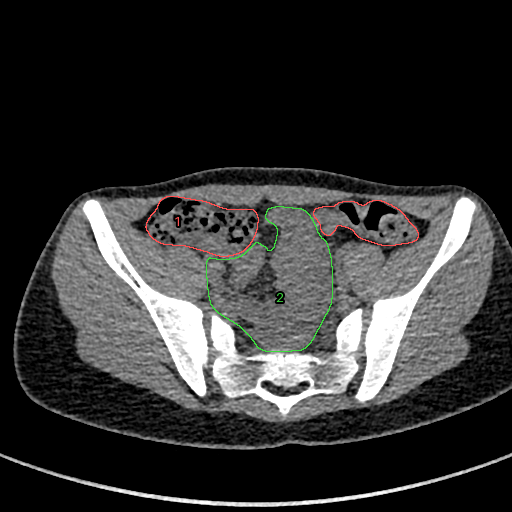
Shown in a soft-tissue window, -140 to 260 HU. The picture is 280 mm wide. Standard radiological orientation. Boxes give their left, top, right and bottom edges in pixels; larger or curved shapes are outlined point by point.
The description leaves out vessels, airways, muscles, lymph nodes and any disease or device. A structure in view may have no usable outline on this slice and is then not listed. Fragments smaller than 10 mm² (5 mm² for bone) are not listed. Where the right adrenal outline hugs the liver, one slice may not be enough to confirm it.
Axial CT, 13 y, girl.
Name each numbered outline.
1: large intestine
2: small intestine
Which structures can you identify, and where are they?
[{"structure": "large intestine", "location": ["outline (166, 196) (202, 200) (227, 209) (253, 209) (258, 217) (255, 235) (243, 251) (228, 256) (219, 256) (184, 245) (160, 243) (149, 235) (145, 226) (159, 201)", "outline (372, 200) (381, 200) (399, 209) (416, 228) (417, 239) (408, 243) (381, 245) (362, 239) (351, 229) (340, 225) (330, 235) (326, 235) (321, 231) (320, 225) (313, 215) (314, 209) (318, 207) (333, 206) (342, 201) (354, 201) (363, 205)"]},
{"structure": "small intestine", "location": ["outline (275, 206) (305, 210) (326, 241) (331, 257) (331, 304) (313, 339) (301, 350) (265, 351) (258, 348) (238, 325) (212, 307) (208, 296) (206, 261) (209, 257) (234, 258) (255, 242) (268, 250) (274, 246) (277, 229) (265, 214) (268, 208)"]},
{"structure": "bones", "location": ["outline (88, 200) (99, 203) (120, 248) (148, 286) (168, 297) (190, 302) (201, 310) (201, 323) (207, 342) (207, 359) (202, 365) (205, 383) (203, 395) (199, 395) (181, 376) (141, 298) (104, 259) (83, 210)", "outline (357, 309) (362, 311) (360, 339) (357, 348) (346, 355) (353, 356) (357, 370) (339, 391) (306, 396) (283, 414) (275, 403) (255, 393) (227, 395) (225, 387) (214, 376) (213, 365) (222, 352) (214, 347) (211, 337) (213, 315) (232, 330) (234, 353) (238, 356) (251, 358) (282, 354) (285, 357) (297, 354) (320, 359) (335, 357) (339, 353) (337, 328) (345, 317) with a hole (263, 379) (280, 385) (294, 385) (307, 379) (311, 386) (300, 394) (279, 397) (260, 387)", "outline (461, 198) (468, 198) (475, 205) (467, 235) (453, 255) (434, 272) (419, 295) (385, 381) (373, 397) (361, 401) (356, 395) (366, 369) (365, 338) (372, 320) (373, 305) (379, 299) (402, 296) (418, 284) (437, 255) (456, 203)"]},
{"structure": "skin surface", "location": ["outline (236, 166) (309, 168) (394, 185) (454, 185) (482, 198) (510, 237) (510, 393) (442, 421) (393, 435) (338, 445) (294, 445) (258, 450) (207, 449) (147, 441) (67, 419) (34, 402) (16, 375) (14, 329) (34, 266) (68, 206) (79, 196) (99, 188) (152, 184) (202, 170)"]}]